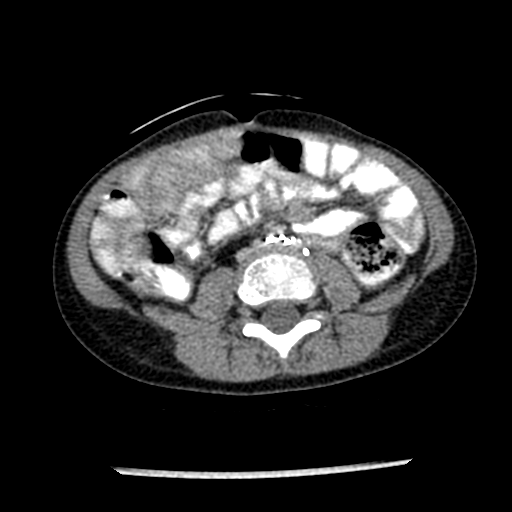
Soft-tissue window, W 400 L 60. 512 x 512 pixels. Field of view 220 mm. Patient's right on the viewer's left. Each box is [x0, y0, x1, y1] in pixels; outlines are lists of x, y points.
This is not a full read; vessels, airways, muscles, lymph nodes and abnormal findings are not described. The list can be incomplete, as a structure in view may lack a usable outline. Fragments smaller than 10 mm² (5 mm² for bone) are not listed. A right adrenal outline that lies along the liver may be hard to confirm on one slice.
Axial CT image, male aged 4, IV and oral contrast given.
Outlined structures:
Small intestine: outline 227,135 237,138 237,158 243,166 273,162 275,168 287,176 306,173 307,137 341,140 373,156 397,173 419,200 424,227 418,249 409,252 383,223 373,217 354,220 337,252 317,247 292,230 291,223 315,219 331,208 372,214 376,210 374,205 351,187 342,200 334,202 312,203 295,198 278,211 263,215 245,231 211,245 208,233 214,218 219,212 236,205 234,200 221,199 199,223 197,233 207,253 203,261 196,264 157,224 140,227 129,237 126,264 144,287 142,295 104,270 90,251 88,237 98,208 112,186 134,167 157,154. The large intestine is at outline 150,226 155,226 177,247 189,268 191,290 186,301 151,293 129,266 129,248 133,237; outline 249,126 300,136 305,147 302,173 295,174 281,171 274,160 251,164 242,163 239,152 240,133; outline 366,220 381,223 405,251 405,259 399,269 372,288 361,285 342,258 342,250 350,227 357,222. Skeleton: outline 274,254 296,256 306,263 311,273 309,280 313,285 312,293 303,299 287,297 273,298 255,305 246,303 238,293 238,289 244,281 246,269 257,259; outline 306,319 316,319 320,323 319,328 304,334 289,349 285,357 282,357 275,348 261,338 255,336 247,336 242,331 247,323 257,323 261,324 272,333 285,334 298,323. Outer skin contour at outline 279,107 325,114 393,146 421,166 448,193 469,227 476,255 473,288 461,314 433,344 399,364 342,383 285,393 230,396 170,389 132,379 100,361 69,329 54,292 52,268 56,237 74,197 111,160 146,135 182,116 217,109 250,117.